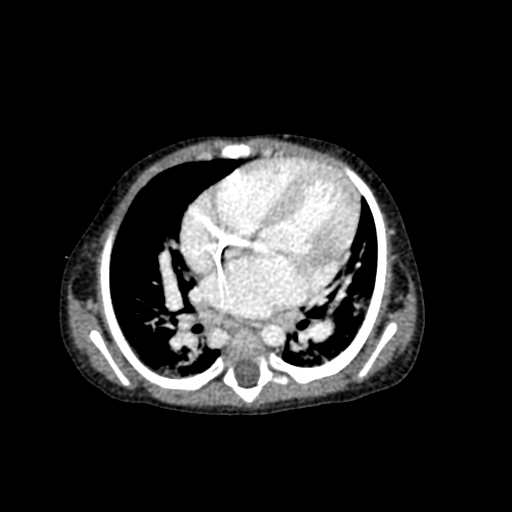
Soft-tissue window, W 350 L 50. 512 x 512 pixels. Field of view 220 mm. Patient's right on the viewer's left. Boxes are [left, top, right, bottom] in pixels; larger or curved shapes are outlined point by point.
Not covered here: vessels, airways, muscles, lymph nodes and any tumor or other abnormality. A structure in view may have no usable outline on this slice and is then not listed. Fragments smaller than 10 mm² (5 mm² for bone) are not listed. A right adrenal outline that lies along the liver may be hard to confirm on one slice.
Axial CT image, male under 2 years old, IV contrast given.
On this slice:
| Label | Position |
|---|---|
| Right lung | outline 216,159 234,160 237,164 187,205 176,237 166,238 157,256 164,309 153,321 171,331 168,345 180,359 173,365 153,367 142,359 127,338 116,315 110,287 114,244 133,200 155,176 187,162; [173, 254, 181, 270]; [179, 278, 191, 294]; [186, 349, 218, 371] |
| Heart | outline 274,157 314,160 345,176 358,195 357,224 345,260 335,276 311,300 300,307 264,318 234,315 214,307 198,294 198,276 182,252 182,224 189,208 203,192 245,164 |
| Spinal canal | [235, 359, 258, 385] |
| Esophagus | [235, 318, 247, 324] |
| Left lung | outline 364,202 371,212 377,244 373,289 364,308 363,317 349,343 339,352 328,356 320,352 319,348 334,331 334,313 346,295 351,282 351,277 345,272 345,266 350,256 350,248 |
| Bones | outline 93,330 95,330 99,334 113,362 127,380 127,384 121,381 101,350 90,338 90,333; outline 110,237 108,255 109,299 115,321 123,339 133,355 144,367 158,376 169,379 186,379 201,374 208,370 220,358 223,365 221,370 199,387 195,389 168,388 149,380 134,367 118,345 106,317 101,287 102,258 106,243; [223, 145, 249, 157]; outline 262,358 266,363 267,369 274,376 285,376 288,379 288,381 283,385 275,383 270,379 261,387 258,393 251,401 246,401 230,385 228,385 224,381 224,378 228,371 231,369 233,372 233,377 240,388 250,389 256,387 258,385 258,380 260,378 260,364; outline 347,170 352,172 367,187 381,215 386,243 383,291 373,325 361,347 350,361 331,375 301,383 288,372 274,367 270,362 270,355 273,354 286,364 299,368 314,368 330,362 342,353 358,334 366,318 376,285 378,235 374,215 366,198 351,180; outline 391,323 395,324 395,331 378,352 365,374 361,376 360,372 372,356 384,332 |
| Skin surface | outline 269,133 308,136 341,146 365,162 389,191 405,225 423,293 423,336 413,365 394,385 358,399 259,415 187,413 123,401 104,393 75,366 60,331 60,285 67,259 77,241 116,182 150,154 192,138 |